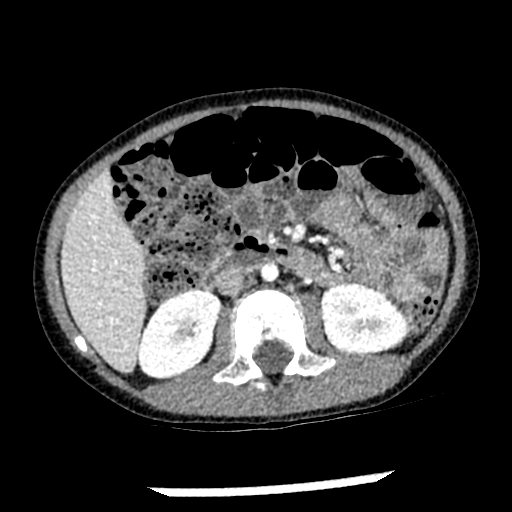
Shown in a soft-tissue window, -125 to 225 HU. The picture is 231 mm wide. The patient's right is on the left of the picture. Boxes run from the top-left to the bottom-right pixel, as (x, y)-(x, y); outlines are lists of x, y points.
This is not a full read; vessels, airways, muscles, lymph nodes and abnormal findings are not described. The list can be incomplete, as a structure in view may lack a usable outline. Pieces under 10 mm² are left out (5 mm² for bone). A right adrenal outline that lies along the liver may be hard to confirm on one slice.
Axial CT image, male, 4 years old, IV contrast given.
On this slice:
[{"structure": "liver", "location": ["outline (104, 170) (108, 172) (112, 210) (141, 252) (144, 315) (135, 365) (128, 372) (115, 369) (90, 344) (66, 301) (61, 275) (62, 244) (69, 219) (84, 192)"]},
{"structure": "large intestine", "location": ["outline (260, 104) (310, 109) (365, 125) (398, 144) (417, 171) (413, 173) (393, 154) (371, 155) (354, 165) (334, 166) (318, 154) (319, 135) (314, 130) (308, 129) (290, 142) (260, 140) (249, 123) (238, 117) (234, 122) (233, 142) (214, 164) (208, 180) (232, 199) (245, 232) (231, 240) (229, 249) (210, 271) (202, 288) (176, 293) (149, 310) (145, 299) (142, 247) (113, 207) (111, 161) (132, 146) (169, 134) (202, 117)", "outline (424, 293) (431, 294) (441, 300) (439, 312) (434, 322) (428, 329) (415, 337) (410, 337) (408, 335) (409, 322) (404, 314) (404, 308) (415, 298)"]},
{"structure": "right kidney", "location": ["outline (192, 291) (209, 292) (220, 302) (208, 351) (198, 363) (174, 377) (156, 378) (147, 375) (139, 362) (140, 341) (146, 325) (163, 303)"]},
{"structure": "duodenum", "location": ["outline (250, 232) (257, 234) (272, 244) (280, 242) (289, 243) (295, 252) (294, 260) (289, 264) (270, 261) (263, 263) (251, 272) (229, 273) (213, 289) (206, 289) (210, 275) (229, 252) (232, 242) (236, 238)"]},
{"structure": "small intestine", "location": ["outline (238, 119) (244, 120) (254, 136) (265, 143) (291, 144) (308, 131) (315, 133) (316, 154) (334, 168) (359, 166) (371, 158) (382, 156) (400, 161) (429, 187) (445, 218) (448, 262) (443, 294) (440, 296) (425, 290) (399, 308) (380, 290) (364, 283) (343, 281) (324, 288) (304, 283) (290, 270) (298, 256) (296, 246) (318, 254) (333, 272) (343, 274) (349, 266) (344, 242) (336, 233) (304, 221) (294, 221) (275, 232) (262, 234) (246, 229) (233, 197) (211, 180) (215, 166) (235, 143)"]},
{"structure": "spinal canal", "location": ["outline (269, 339) (283, 340) (291, 346) (293, 351) (291, 359) (283, 369) (277, 373) (268, 373) (264, 371) (252, 357) (253, 351) (256, 346) (261, 342)"]},
{"structure": "left kidney", "location": ["outline (343, 283) (358, 284) (376, 290) (394, 306) (407, 325) (401, 343) (389, 349) (366, 353) (344, 351) (329, 342) (322, 321) (321, 299) (327, 290)"]},
{"structure": "bones", "location": ["(75, 336)-(86, 351)", "outline (263, 290) (280, 292) (294, 302) (299, 302) (294, 306) (301, 313) (306, 348) (325, 359) (333, 359) (334, 364) (316, 375) (286, 374) (284, 371) (294, 351) (283, 339) (276, 336) (266, 338) (271, 329) (264, 327) (260, 342) (254, 346) (251, 357) (261, 375) (236, 385) (228, 381) (215, 381) (213, 378) (234, 360) (234, 309) (244, 298)", "(253, 382)-(265, 392)"]},
{"structure": "skin surface", "location": ["outline (276, 88) (322, 92) (369, 108) (413, 131) (440, 156) (465, 195) (477, 233) (479, 277) (469, 312) (446, 347) (410, 386) (392, 399) (368, 409) (257, 425) (171, 423) (134, 414) (77, 376) (54, 350) (44, 332) (33, 289) (34, 252) (44, 213) (57, 189) (82, 161) (151, 114) (202, 96)"]}]